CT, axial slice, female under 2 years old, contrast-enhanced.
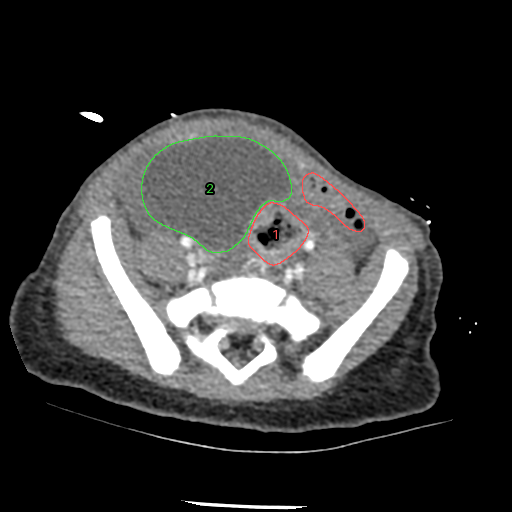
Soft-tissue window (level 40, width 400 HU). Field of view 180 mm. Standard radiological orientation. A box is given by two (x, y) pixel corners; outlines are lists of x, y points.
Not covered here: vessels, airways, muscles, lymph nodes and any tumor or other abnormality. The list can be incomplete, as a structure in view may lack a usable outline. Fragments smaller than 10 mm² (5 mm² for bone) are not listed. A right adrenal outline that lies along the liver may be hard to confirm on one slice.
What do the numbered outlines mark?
1: large intestine
2: urinary bladder
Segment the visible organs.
Large intestine at outline (270, 202) (284, 206) (308, 228) (307, 236) (300, 247) (286, 259) (274, 265) (264, 261) (248, 244) (248, 236) (257, 214); outline (311, 172) (319, 175) (331, 184) (359, 212) (364, 220) (364, 228) (361, 231) (349, 229) (323, 207) (306, 202) (302, 192) (302, 179) (306, 174). Urinary bladder at outline (214, 135) (245, 137) (265, 146) (281, 160) (291, 183) (289, 198) (269, 200) (263, 204) (244, 237) (229, 250) (221, 252) (208, 251) (191, 237) (154, 220) (148, 214) (141, 194) (144, 171) (155, 154) (178, 141). Bones at outline (100, 216) (105, 216) (110, 221) (112, 243) (128, 279) (163, 324) (179, 352) (178, 366) (170, 374) (158, 373) (151, 366) (131, 320) (103, 272) (91, 231) (91, 223); outline (235, 277) (256, 277) (279, 287) (285, 295) (278, 304) (282, 306) (289, 297) (294, 298) (318, 319) (317, 329) (304, 338) (295, 340) (290, 332) (277, 322) (258, 322) (251, 318) (202, 311) (186, 326) (180, 327) (168, 317) (166, 307) (171, 300) (198, 288) (203, 287) (208, 291) (214, 306) (216, 297) (211, 289) (212, 285); outline (219, 328) (228, 331) (218, 342) (219, 352) (236, 369) (241, 369) (263, 351) (265, 343) (261, 339) (262, 336) (264, 336) (274, 347) (276, 352) (275, 358) (271, 362) (261, 365) (241, 383) (232, 383) (217, 367) (196, 355) (186, 342) (189, 335) (196, 337) (201, 342); outline (389, 249) (395, 250) (408, 265) (407, 273) (399, 287) (343, 357) (333, 375) (322, 381) (313, 381) (303, 372) (306, 357) (320, 347) (364, 304) (381, 277) (386, 253). Skin surface at outline (206, 108) (246, 110) (283, 123) (343, 173) (410, 210) (425, 224) (439, 257) (441, 284) (433, 344) (439, 384) (434, 400) (423, 411) (359, 427) (297, 434) (262, 434) (140, 413) (47, 381) (26, 363) (12, 330) (12, 302) (80, 186) (106, 158) (144, 130) (177, 114).